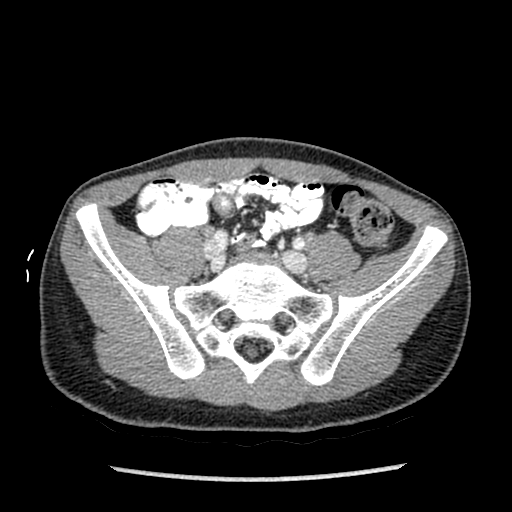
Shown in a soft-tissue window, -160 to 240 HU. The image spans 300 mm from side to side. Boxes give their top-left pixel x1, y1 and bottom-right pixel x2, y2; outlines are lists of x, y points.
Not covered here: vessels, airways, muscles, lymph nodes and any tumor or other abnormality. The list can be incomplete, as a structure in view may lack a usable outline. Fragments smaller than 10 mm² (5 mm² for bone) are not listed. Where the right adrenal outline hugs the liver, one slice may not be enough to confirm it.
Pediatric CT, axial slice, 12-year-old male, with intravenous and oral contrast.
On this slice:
Large intestine: outline [159, 176, 173, 176, 184, 182, 213, 187, 215, 191, 209, 199, 209, 221, 195, 227, 172, 225, 161, 235, 153, 238, 143, 234, 134, 222, 134, 204, 141, 187]; outline [338, 183, 361, 187, 370, 199, 385, 205, 392, 212, 395, 221, 394, 228, 387, 241, 380, 248, 371, 249, 359, 245, 354, 240, 347, 218, 336, 213, 331, 208, 328, 201, 329, 190]. Small intestine: outline [253, 172, 274, 176, 290, 186, 303, 182, 321, 182, 325, 189, 323, 209, 311, 223, 279, 233, 265, 246, 233, 252, 229, 246, 229, 237, 247, 230, 259, 230, 264, 223, 265, 211, 274, 211, 278, 205, 258, 193, 252, 193, 247, 206, 232, 215, 221, 217, 214, 210, 211, 199, 218, 181, 240, 178]. Bones: outline [89, 204, 96, 205, 103, 232, 120, 263, 143, 283, 168, 286, 169, 306, 203, 359, 204, 367, 197, 375, 183, 379, 170, 370, 158, 337, 143, 312, 92, 249, 76, 216, 80, 208]; outline [243, 262, 274, 265, 304, 289, 328, 295, 332, 305, 329, 318, 313, 333, 306, 333, 310, 342, 295, 358, 273, 360, 251, 383, 232, 359, 212, 355, 199, 343, 196, 337, 204, 328, 196, 330, 174, 301, 177, 288, 208, 283, 228, 268] with a hole [256, 332, 269, 338, 275, 347, 262, 362, 250, 364, 235, 352, 233, 341, 243, 333, 252, 335]; outline [427, 226, 442, 231, 447, 238, 445, 242, 416, 276, 369, 317, 345, 349, 331, 379, 318, 385, 309, 382, 301, 372, 302, 364, 337, 315, 338, 296, 360, 296, 386, 282, 408, 260]. Skin surface at outline [234, 136, 294, 140, 340, 152, 422, 192, 448, 213, 465, 247, 471, 306, 459, 356, 449, 374, 432, 392, 404, 409, 358, 425, 308, 433, 195, 432, 119, 424, 83, 408, 53, 385, 40, 355, 38, 278, 46, 246, 67, 199, 84, 182, 103, 172, 199, 142].